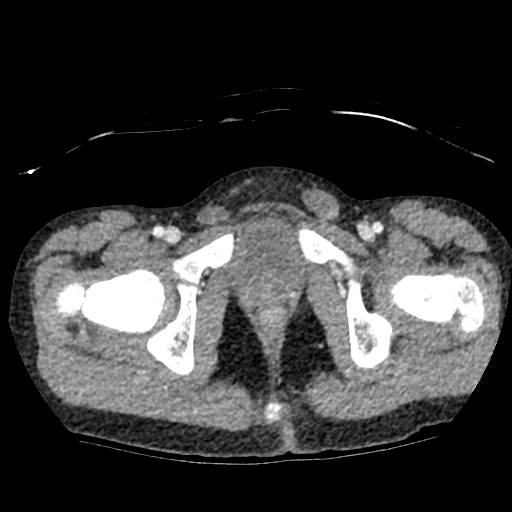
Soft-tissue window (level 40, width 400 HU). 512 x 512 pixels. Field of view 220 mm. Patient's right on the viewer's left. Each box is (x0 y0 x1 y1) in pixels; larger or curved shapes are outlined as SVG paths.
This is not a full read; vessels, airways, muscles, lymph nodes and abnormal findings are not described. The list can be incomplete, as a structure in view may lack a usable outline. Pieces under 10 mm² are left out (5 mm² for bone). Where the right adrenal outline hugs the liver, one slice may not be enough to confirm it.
CT, axial slice, boy, 7 years old, contrast-enhanced.
Structures:
Right proximal femur: outline M136 270L153 273L166 293L165 309L160 320L152 328L130 332L91 321L81 313L60 317L59 296L65 288L73 284L87 288Z; 8.8 cm²
Urinary bladder: outline M260 220L275 221L284 226L292 235L301 262V268L295 276L284 280L259 282L243 280L237 276L234 259L242 233L250 224Z; 6.3 cm²
Prostate: (242 284 291 308); 1.8 cm²
Rectum: (257 306 287 342); 1.5 cm²
Left proximal femur: outline M411 275H445L470 279L477 286L482 298L481 323L468 332L463 329V320L458 315L448 321L427 320L404 310L390 298L388 291L399 280Z; 7.0 cm²
Other bones: outline M181 284L193 286L197 290L195 294L196 316L193 337V367L186 374L172 371L147 348L148 340L177 317L181 304L178 286Z; outline M226 234H231L233 240L229 259L217 267L206 266L201 271L197 283L181 277L173 268L174 263L177 260H181Z; outline M303 229L315 232L340 250L349 260L351 267L348 270L346 269V266L343 263L335 259H328L322 263H318L308 259L304 254L299 240L300 231Z; (346 280 391 368)
Skin surface: outline M266 166L314 174L361 198L427 195L456 200L478 211L510 239L511 271L507 299L510 304L487 363L467 398L448 419L405 439L362 449L314 454L261 458L178 455L105 441L70 428L34 382L11 326L12 281L28 242L51 220L74 210L104 205H175L194 197L229 174Z